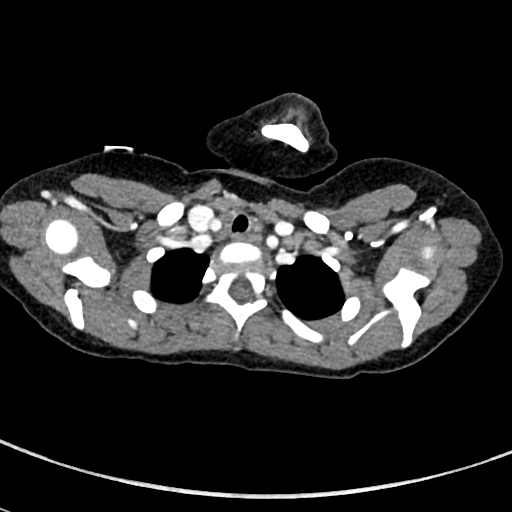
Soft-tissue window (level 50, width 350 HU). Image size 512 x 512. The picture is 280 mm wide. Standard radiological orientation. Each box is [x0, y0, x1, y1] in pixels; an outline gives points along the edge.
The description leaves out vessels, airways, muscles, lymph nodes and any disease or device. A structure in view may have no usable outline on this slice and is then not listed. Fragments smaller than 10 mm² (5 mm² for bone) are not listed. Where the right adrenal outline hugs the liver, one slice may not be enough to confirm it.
CT, axial slice, male aged 6, with contrast.
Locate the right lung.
At [152, 248, 207, 301].
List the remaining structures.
Spinal canal: [230, 276, 253, 304]
Esophagus: [246, 232, 262, 242]
Left lung: outline 305,253 318,256 332,269 339,276 345,293 341,308 333,315 321,320 301,319 287,309 276,294 277,269 281,265 292,263 299,255
Bones: [46, 220, 76, 253]; [63, 257, 109, 287]; [64, 289, 83, 328]; [133, 290, 155, 312]; [147, 247, 164, 261]; [158, 202, 183, 225]; [203, 268, 215, 282]; outline 230,273 235,274 235,276 232,278 227,288 227,294 238,305 243,305 247,303 252,304 260,299 265,300 266,302 266,304 262,308 249,315 239,329 236,320 224,307 216,302 212,302 207,299 219,282 220,278 224,274; [221, 243, 259, 262]; [246, 272, 264, 292]; outline 284,123 294,125 301,132 308,143 308,147 305,151 299,150 284,141 267,137 262,133 262,128 266,125; outline 285,310 288,311 305,326 318,333 321,336 321,339 319,341 312,341 298,335 284,320 283,312; [304, 212, 329, 233]; [322, 252, 339, 271]; [342, 297, 359, 321]; outline 381,312 386,313 374,321 353,343 349,343 351,336 369,323 377,314; outline 402,268 419,274 428,280 426,285 418,288 412,294 420,308 420,316 412,330 411,340 405,346 402,345 404,338 403,328 399,318 399,311 384,292 385,285 391,281
Skin surface: outline 283,94 299,94 315,104 343,161 386,157 424,166 462,189 486,217 502,254 497,281 467,321 427,356 396,371 341,379 224,365 156,364 104,358 78,351 55,338 1,290 1,191 30,174 111,146 131,148 189,168 207,166 212,161 208,135 214,126